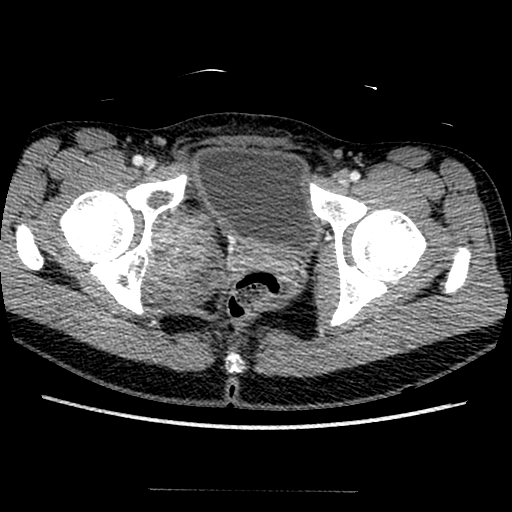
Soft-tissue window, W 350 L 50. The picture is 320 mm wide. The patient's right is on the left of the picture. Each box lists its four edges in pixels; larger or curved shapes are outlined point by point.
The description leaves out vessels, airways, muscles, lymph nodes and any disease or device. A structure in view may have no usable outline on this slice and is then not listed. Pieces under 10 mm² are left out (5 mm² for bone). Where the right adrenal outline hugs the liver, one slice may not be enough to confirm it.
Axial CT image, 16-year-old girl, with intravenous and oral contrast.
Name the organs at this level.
Right proximal femur, urinary bladder, rectum, uterus and cervix and left proximal femur.
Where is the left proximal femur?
Outline (381, 210) (394, 210) (406, 216) (425, 241) (423, 252) (416, 263) (404, 275) (391, 280) (375, 279) (364, 273) (356, 262) (352, 248) (353, 236) (359, 224) (368, 216); outline (460, 248) (465, 248) (469, 252) (467, 271) (463, 281) (459, 286) (453, 290) (448, 290) (445, 286) (446, 282) (454, 263) (455, 253).
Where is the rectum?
At left=225, top=269, right=282, bottom=335.
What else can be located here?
- Right proximal femur: left=17, top=226, right=41, bottom=269; outline (95, 190) (110, 192) (117, 196) (127, 207) (132, 220) (132, 234) (127, 246) (117, 256) (103, 261) (88, 260) (76, 253) (68, 243) (59, 222) (79, 197)
- Urinary bladder: outline (213, 147) (289, 153) (306, 163) (307, 194) (320, 229) (318, 242) (311, 251) (293, 253) (247, 245) (211, 212) (196, 188) (192, 166) (198, 151)
- Uterus and cervix: left=236, top=247, right=293, bottom=274
- Other bones: outline (182, 174) (186, 177) (183, 197) (172, 208) (161, 211) (151, 224) (151, 245) (148, 247) (149, 251) (146, 251) (148, 261) (139, 287) (142, 311) (137, 313) (119, 303) (90, 270) (96, 262) (113, 259) (124, 251) (128, 252) (135, 248) (141, 241) (145, 225) (143, 214) (128, 203) (126, 192) (143, 183) (166, 181); left=225, top=353, right=241, bottom=372; outline (312, 183) (326, 191) (361, 202) (367, 208) (363, 216) (350, 223) (343, 231) (344, 260) (350, 267) (356, 265) (364, 274) (381, 281) (386, 286) (385, 292) (371, 299) (352, 317) (338, 325) (331, 323) (340, 300) (335, 234) (331, 224) (314, 212) (310, 193)
- Skin surface: outline (217, 112) (283, 116) (353, 142) (440, 144) (473, 159) (492, 180) (510, 219) (510, 298) (491, 348) (446, 375) (396, 395) (330, 409) (268, 412) (235, 407) (192, 407) (135, 397) (81, 377) (22, 345) (12, 331) (1, 298) (0, 229) (1, 213) (14, 172) (32, 134) (44, 125) (67, 120) (157, 128)